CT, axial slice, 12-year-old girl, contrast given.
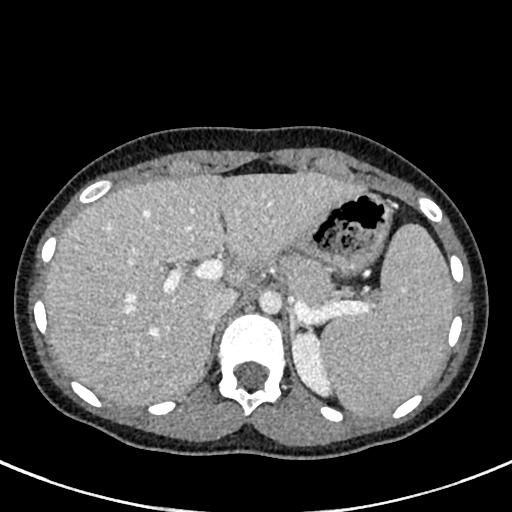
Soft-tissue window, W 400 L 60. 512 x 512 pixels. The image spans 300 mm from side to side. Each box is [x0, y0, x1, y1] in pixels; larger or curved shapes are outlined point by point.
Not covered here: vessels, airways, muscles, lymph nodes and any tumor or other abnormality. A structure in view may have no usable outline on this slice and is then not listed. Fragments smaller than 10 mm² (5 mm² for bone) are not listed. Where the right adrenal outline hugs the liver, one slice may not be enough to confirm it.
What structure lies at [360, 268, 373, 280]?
Large intestine.
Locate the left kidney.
Outline 301,331 311,332 317,338 323,362 332,384 332,392 327,396 322,396 310,388 304,382 296,369 291,351 291,341 294,335.
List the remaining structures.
Spinal canal: outline 244,362 257,362 265,368 265,381 258,387 244,387 236,378 236,368 238,365
Liver: outline 292,173 318,174 367,189 331,205 302,235 266,258 244,278 231,306 223,315 209,321 203,368 187,390 147,405 127,405 104,397 62,368 50,344 44,289 58,239 82,211 111,192 152,180 189,175 229,177
Spleen: outline 408,223 418,224 427,231 438,247 451,278 455,307 445,352 434,378 423,390 384,414 357,414 347,409 336,396 321,347 321,333 336,318 376,310 382,290 380,272 386,251 394,233
Stomach: outline 362,194 379,196 392,219 381,252 369,267 357,274 346,273 293,246 328,210 344,200
Pancreas: outline 288,253 310,258 327,270 332,286 332,299 328,303 321,307 313,307 290,293 278,267 279,257
Right adrenal gland: [205, 324, 215, 363]
Left adrenal gland: outline 288,306 291,306 293,308 296,316 302,323 313,327 313,331 310,331 302,327 298,327 290,340 289,315 287,309
Bones: outline 38,301 40,301 43,304 46,316 46,327 43,332 38,328 34,317 34,306; [42, 237, 56, 261]; outline 72,382 77,382 88,389 96,397 100,405 92,405 80,397 74,391 72,387; outline 101,181 106,181 109,183 109,188 102,195 90,202 83,202 80,200 80,196 86,188 92,184; [149, 401, 174, 414]; outline 249,314 267,318 278,328 281,334 284,364 278,383 280,394 273,401 263,401 246,414 237,400 223,395 220,391 222,359 219,354 226,329 237,318 with a hole 249,360 265,365 270,371 264,389 253,394 248,394 241,388 236,389 236,379 232,373 236,364; [321, 407, 342, 421]; outline 416,395 419,395 421,399 411,411 399,417 393,416 394,412 404,402; outline 422,198 430,200 439,208 441,211 441,218 439,221 434,221 430,219 422,211 420,208 419,201; [448, 316, 461, 346]; [450, 256, 463, 281]
Skin surface: outline 191,126 323,126 347,130 399,154 449,197 467,223 483,262 488,318 483,349 473,375 462,394 444,414 398,441 332,458 282,459 243,453 180,455 128,445 65,415 42,394 24,361 14,320 16,271 34,223 66,183 96,158 140,136